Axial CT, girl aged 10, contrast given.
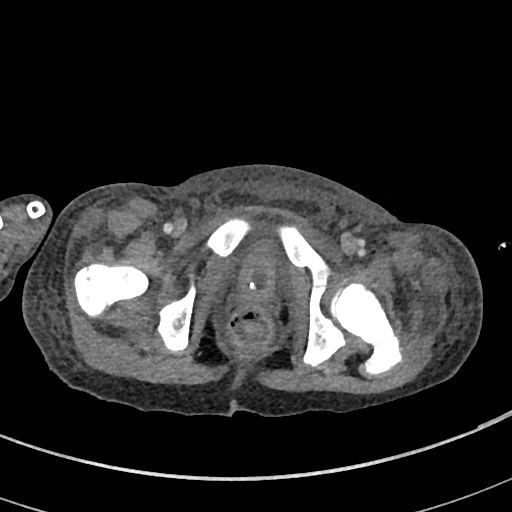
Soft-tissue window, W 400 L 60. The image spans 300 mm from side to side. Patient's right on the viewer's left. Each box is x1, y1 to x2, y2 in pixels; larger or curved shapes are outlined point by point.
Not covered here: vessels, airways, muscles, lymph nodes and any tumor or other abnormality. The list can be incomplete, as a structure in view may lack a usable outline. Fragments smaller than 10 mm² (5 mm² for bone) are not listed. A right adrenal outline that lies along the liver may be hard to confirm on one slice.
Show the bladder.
Outline [267, 237, 273, 238, 277, 250, 274, 288, 267, 298, 259, 301, 250, 301, 244, 299, 238, 292, 238, 276, 250, 246].
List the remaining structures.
- Upper right femur: outline [96, 262, 108, 265, 127, 264, 139, 268, 149, 278, 147, 290, 132, 299, 112, 303, 98, 317, 90, 317, 83, 311, 76, 297, 74, 276, 84, 266]
- Rectum: outline [252, 304, 263, 306, 272, 313, 276, 323, 276, 336, 273, 343, 264, 352, 247, 356, 237, 352, 232, 347, 227, 337, 226, 328, 229, 316, 233, 310, 243, 305]
- Upper left femur: outline [351, 282, 364, 284, 376, 296, 401, 345, 401, 360, 384, 373, 372, 375, 364, 369, 363, 364, 373, 352, 372, 345, 342, 327, 333, 316, 332, 302, 336, 293, 343, 285]
- Remaining bones: x1=27 y1=201 x2=44 y2=218; outline [192, 287, 195, 291, 195, 294, 189, 320, 187, 345, 180, 350, 169, 349, 158, 330, 160, 323, 160, 312, 167, 305, 182, 299]; outline [231, 220, 243, 221, 247, 225, 247, 229, 235, 247, 227, 255, 223, 256, 215, 252, 209, 246, 208, 241, 212, 234, 219, 227]; outline [283, 228, 294, 228, 326, 266, 327, 276, 319, 300, 319, 308, 322, 315, 340, 331, 344, 340, 343, 345, 316, 365, 304, 361, 308, 346, 310, 298, 314, 279, 309, 267, 306, 265, 297, 266, 289, 258, 282, 240, 281, 230]
- Body surface (skin): outline [245, 164, 281, 165, 318, 174, 376, 201, 399, 218, 431, 224, 455, 236, 475, 262, 483, 296, 479, 335, 460, 368, 434, 387, 382, 405, 348, 413, 310, 411, 284, 417, 254, 413, 184, 415, 145, 411, 90, 397, 57, 379, 46, 366, 26, 326, 19, 296, 14, 292, 1, 298, 1, 199, 32, 194, 58, 208, 84, 192, 107, 184, 135, 182, 165, 186, 208, 170]